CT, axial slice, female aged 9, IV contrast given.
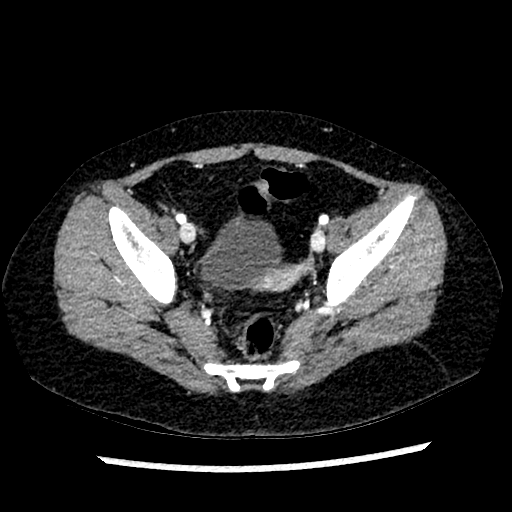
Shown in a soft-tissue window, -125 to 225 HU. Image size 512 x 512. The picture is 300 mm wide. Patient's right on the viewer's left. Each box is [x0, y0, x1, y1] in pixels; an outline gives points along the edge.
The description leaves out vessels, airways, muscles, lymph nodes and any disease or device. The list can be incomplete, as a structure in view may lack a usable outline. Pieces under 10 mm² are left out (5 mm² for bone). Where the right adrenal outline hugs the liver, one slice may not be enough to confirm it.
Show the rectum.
Outline 258,312 266,315 270,319 274,328 274,342 270,351 265,357 258,360 251,360 245,357 242,352 242,329 247,319 252,314.
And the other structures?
- Urinary bladder: outline 238,217 271,223 276,231 282,258 254,283 241,289 229,289 203,279 201,264 220,229
- Large intestine: outline 269,165 283,170 299,170 303,172 310,180 309,190 301,197 291,201 270,201 268,203 268,210 264,214 257,217 248,217 242,214 238,208 237,191 243,184 254,181 258,177 260,170
- Uterus and cervix: outline 285,263 308,263 308,266 301,276 286,290 250,290 267,274
- Bones: outline 112,207 117,207 125,213 172,263 174,293 167,303 157,300 148,292 118,251 109,222 109,212; outline 292,360 295,360 299,363 297,369 292,372 278,374 273,381 273,386 268,390 263,388 263,385 266,381 265,377 241,378 237,376 235,381 240,387 237,391 233,391 229,388 226,379 222,375 216,373 210,374 204,368 204,366 208,363 224,366 271,366 280,365; outline 408,196 415,197 412,209 392,247 343,301 334,306 331,305 327,298 326,286 334,260 370,232
- Skin surface: outline 251,109 296,112 346,128 420,165 458,201 485,239 501,285 499,306 487,349 479,368 469,380 415,407 344,431 282,439 209,439 190,437 87,409 52,393 34,379 24,363 1,298 1,275 19,240 57,190 95,155 155,128 197,114